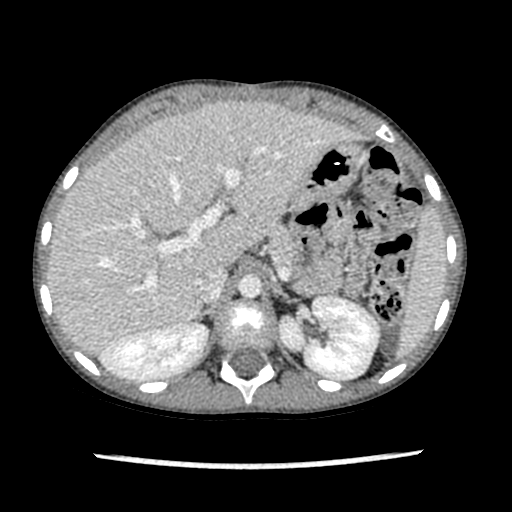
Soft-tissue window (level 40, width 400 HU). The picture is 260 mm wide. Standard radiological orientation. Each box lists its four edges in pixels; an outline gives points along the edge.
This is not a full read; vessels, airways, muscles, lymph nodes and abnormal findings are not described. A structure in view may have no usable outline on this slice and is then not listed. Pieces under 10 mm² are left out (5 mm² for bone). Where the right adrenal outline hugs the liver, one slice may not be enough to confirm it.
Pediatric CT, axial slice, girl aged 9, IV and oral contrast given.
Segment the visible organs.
| Label | Position |
|---|---|
| Spinal canal | left=230, top=347, right=261, bottom=375 |
| Liver | outline (225, 100) (282, 104) (294, 112) (318, 116) (370, 139) (341, 139) (318, 154) (293, 187) (271, 228) (226, 267) (228, 273) (216, 301) (211, 300) (188, 319) (118, 335) (101, 345) (92, 356) (62, 331) (48, 288) (52, 237) (64, 200) (89, 167) (146, 126) |
| Spleen | outline (429, 203) (436, 207) (443, 231) (445, 250) (443, 284) (437, 307) (422, 337) (408, 353) (396, 361) (417, 244) (419, 217) (423, 208) |
| Stomach | outline (343, 142) (353, 142) (357, 150) (357, 170) (353, 180) (348, 185) (305, 205) (296, 205) (293, 197) (306, 174) (327, 149) |
| Pancreas | left=269, top=224, right=293, bottom=273 |
| Small intestine | outline (335, 195) (356, 200) (381, 230) (368, 254) (367, 274) (358, 294) (318, 293) (305, 296) (292, 287) (296, 264) (290, 220) (306, 206) |
| Large intestine | outline (374, 143) (389, 148) (423, 192) (401, 313) (392, 325) (383, 323) (368, 306) (372, 285) (368, 273) (369, 259) (384, 230) (384, 225) (368, 207) (361, 186) (364, 160) |
| Right adrenal gland | left=196, top=303, right=217, bottom=320 |
| Left adrenal gland | left=270, top=280, right=300, bottom=304 |
| Right kidney | outline (190, 322) (205, 325) (207, 340) (197, 360) (176, 375) (156, 380) (131, 379) (111, 372) (98, 359) (100, 350) (114, 340) (138, 332) |
| Left kidney | outline (322, 295) (355, 302) (379, 324) (379, 342) (366, 370) (355, 378) (337, 380) (318, 374) (304, 363) (302, 349) (292, 351) (279, 338) (277, 324) (283, 316) (290, 315) (310, 338) (320, 339) (322, 331) (312, 311) (312, 302) |
| Bones | left=40, top=285, right=52, bottom=313; left=41, top=222, right=51, bottom=244; left=63, top=167, right=77, bottom=188; left=74, top=352, right=99, bottom=374; left=140, top=382, right=166, bottom=392; outline (244, 299) (251, 299) (263, 305) (273, 316) (276, 329) (275, 341) (268, 348) (250, 348) (246, 351) (230, 353) (219, 340) (217, 325) (220, 316) (228, 306); outline (225, 361) (232, 369) (235, 375) (238, 378) (245, 381) (249, 381) (255, 378) (259, 374) (259, 372) (268, 364) (273, 370) (273, 375) (254, 390) (251, 395) (250, 402) (247, 403) (240, 389) (226, 381) (221, 376) (222, 366); left=318, top=379, right=340, bottom=391; left=376, top=125, right=394, bottom=142; left=379, top=364, right=405, bottom=383; left=425, top=175, right=440, bottom=200; left=434, top=300, right=449, bottom=329; left=446, top=236, right=456, bottom=262 |
| Skin surface | outline (190, 79) (238, 82) (299, 80) (339, 88) (387, 115) (433, 166) (461, 220) (466, 244) (465, 276) (457, 308) (443, 339) (423, 366) (404, 383) (369, 401) (316, 413) (176, 413) (106, 395) (85, 382) (61, 357) (40, 318) (32, 278) (34, 239) (44, 202) (65, 166) (115, 111) (153, 88) |